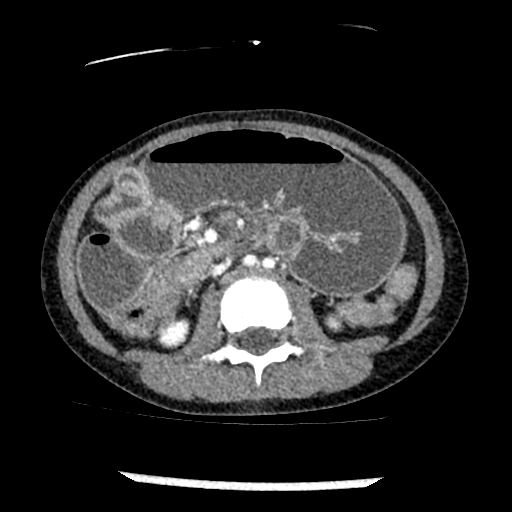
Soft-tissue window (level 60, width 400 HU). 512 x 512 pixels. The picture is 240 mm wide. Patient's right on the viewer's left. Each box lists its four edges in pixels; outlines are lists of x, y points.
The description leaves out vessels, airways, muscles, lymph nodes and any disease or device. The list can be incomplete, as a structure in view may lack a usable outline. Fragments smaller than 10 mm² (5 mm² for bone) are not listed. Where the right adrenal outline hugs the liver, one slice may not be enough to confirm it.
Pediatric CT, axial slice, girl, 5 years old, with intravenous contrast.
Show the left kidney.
At left=324, top=314, right=343, bottom=331.
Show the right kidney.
Outline (185, 318) (188, 321) (188, 330) (183, 342) (175, 347) (165, 347) (162, 345) (159, 341) (159, 335) (161, 331) (168, 325).
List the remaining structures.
Small intestine: outline (236, 127) (274, 129) (321, 140) (345, 152) (373, 173) (394, 198) (405, 222) (406, 242) (394, 268) (377, 287) (364, 293) (349, 296) (323, 293) (292, 275) (286, 257) (274, 253) (264, 242) (237, 255) (229, 255) (225, 243) (245, 240) (252, 233) (253, 224) (245, 210) (220, 204) (188, 215) (181, 221) (176, 246) (132, 298) (114, 309) (95, 309) (80, 284) (77, 254) (88, 234) (109, 231) (94, 217) (93, 208) (108, 193) (119, 171) (136, 166) (147, 152) (164, 144) (202, 132)
Large intestine: outline (214, 245) (222, 246) (222, 252) (210, 262) (204, 277) (182, 297) (175, 318) (157, 333) (146, 338) (128, 336) (118, 332) (105, 321) (103, 314) (130, 302) (161, 265) (175, 262) (199, 248); outline (409, 261) (413, 262) (416, 267) (416, 284) (412, 294) (394, 309) (396, 318) (393, 322) (369, 327) (355, 326) (345, 321) (336, 312) (336, 305) (344, 300) (359, 298) (374, 301) (384, 292) (384, 286) (394, 271) (403, 263)
Bones: outline (286, 342) (292, 346) (300, 348) (302, 351) (299, 354) (292, 352) (283, 361) (273, 361) (266, 365) (261, 371) (259, 384) (256, 382) (254, 367) (248, 361) (233, 364) (227, 357) (224, 357) (218, 361) (207, 357) (203, 358) (203, 356) (207, 356) (209, 354) (210, 355) (229, 344) (236, 349) (245, 350) (255, 356) (261, 356) (272, 348) (279, 347); outline (246, 277) (274, 281) (283, 290) (293, 319) (291, 318) (279, 329) (260, 325) (248, 326) (240, 331) (230, 332) (220, 319) (221, 301) (225, 291) (233, 283)
Skin surface: outline (259, 109) (297, 110) (336, 120) (386, 146) (415, 167) (439, 194) (459, 231) (468, 270) (463, 308) (446, 340) (427, 361) (395, 384) (358, 401) (320, 411) (276, 416) (206, 416) (163, 409) (139, 399) (100, 375) (78, 357) (58, 333) (44, 303) (40, 277) (48, 226) (61, 199) (78, 177) (122, 144) (185, 116)